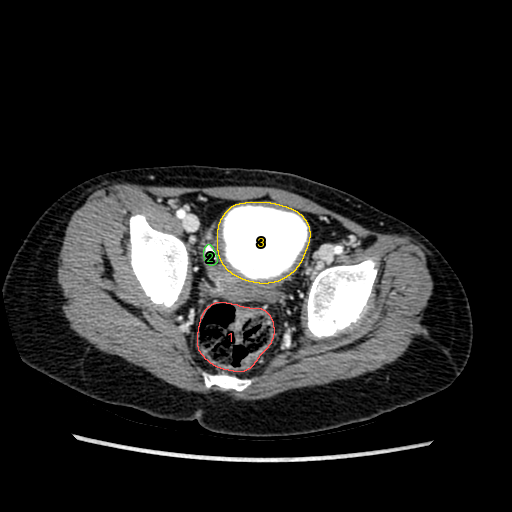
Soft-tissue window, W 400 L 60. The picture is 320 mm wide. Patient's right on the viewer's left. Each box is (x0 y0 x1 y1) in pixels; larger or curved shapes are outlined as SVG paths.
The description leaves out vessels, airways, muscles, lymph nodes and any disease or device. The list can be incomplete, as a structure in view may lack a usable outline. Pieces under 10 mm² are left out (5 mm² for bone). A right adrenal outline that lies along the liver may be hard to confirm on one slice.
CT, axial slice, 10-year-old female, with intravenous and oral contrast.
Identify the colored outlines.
1: rectum
2: small intestine
3: urinary bladder
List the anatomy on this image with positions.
Rectum: outline M215 302L261 308L273 321L274 334L271 343L254 364L244 371L217 367L205 359L198 350L197 332L200 318L204 310Z
Small intestine: (203 244 217 265)
Urinary bladder: outline M245 202H270L286 206L301 214L309 226V242L301 262L293 272L278 281L259 283L242 279L228 271L219 258L217 229L220 219L231 206Z
Bones: outline M136 215H142L152 229L175 238L183 245L187 253L188 263L184 283L177 299L168 307L154 303L146 295L133 271L130 219Z; outline M205 374L206 377L226 375L234 377L239 380H249L250 382L239 391L233 388H223L215 383L208 387L205 383Z; outline M368 259L374 263L376 274L360 316L332 335L320 337L314 335L309 328L308 306L316 276L328 268L353 266Z
Skin surface: outline M182 165L255 168L295 174L356 196L417 230L451 267L469 303L471 348L456 379L434 395L367 421L308 435L256 441L214 433L190 422L161 420L132 409L108 405L32 368L18 349L1 297V280L28 231L53 202L90 178L118 170Z